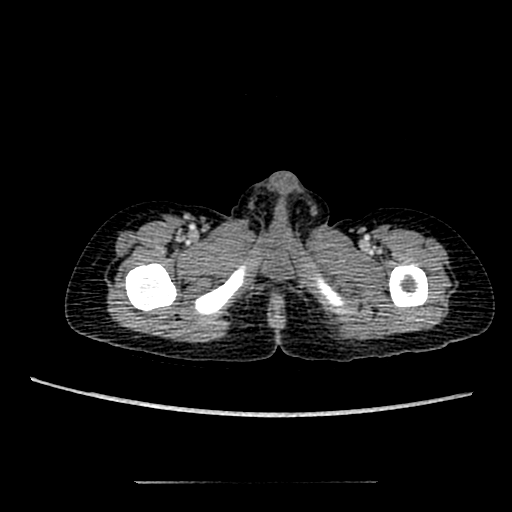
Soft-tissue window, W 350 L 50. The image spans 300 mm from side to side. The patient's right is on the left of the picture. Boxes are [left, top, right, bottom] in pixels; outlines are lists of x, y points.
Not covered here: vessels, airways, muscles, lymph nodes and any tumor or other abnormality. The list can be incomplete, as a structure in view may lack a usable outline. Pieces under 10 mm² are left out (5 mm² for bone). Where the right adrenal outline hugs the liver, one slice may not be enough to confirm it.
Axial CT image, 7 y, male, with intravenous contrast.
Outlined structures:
Prostate gland at [265, 260, 290, 284]. Upper right femur: [125, 263, 176, 311]. Upper left femur at [389, 265, 427, 306]. Remaining bones: outline 242,266 244,273 242,277 242,282 226,302 214,312 199,312 196,309 196,300 223,285 232,274; [319, 280, 342, 305]. Body surface (skin): outline 277,172 296,177 339,219 358,218 381,208 399,207 424,212 447,224 471,248 487,274 494,301 489,325 474,337 432,353 342,362 317,362 276,354 250,363 185,361 131,351 85,337 70,326 65,311 68,282 85,246 110,217 129,206 149,201 171,201 227,210 248,188.